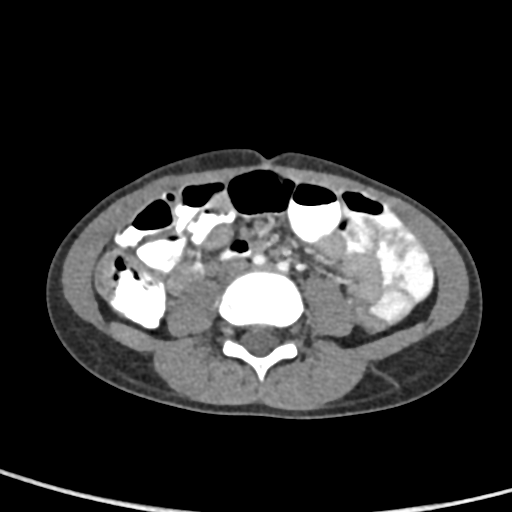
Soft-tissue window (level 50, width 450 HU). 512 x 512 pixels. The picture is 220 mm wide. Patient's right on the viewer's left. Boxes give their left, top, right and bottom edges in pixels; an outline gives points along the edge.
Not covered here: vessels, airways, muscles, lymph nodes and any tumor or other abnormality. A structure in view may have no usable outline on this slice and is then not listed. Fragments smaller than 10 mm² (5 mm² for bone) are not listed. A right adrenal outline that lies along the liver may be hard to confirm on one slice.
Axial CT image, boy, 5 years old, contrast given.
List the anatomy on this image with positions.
[{"structure": "large intestine", "location": ["outline (167, 233) (185, 235) (185, 251) (165, 283) (163, 320) (159, 327) (149, 329) (115, 314) (95, 290) (94, 275) (98, 261) (105, 252) (115, 249) (133, 252) (142, 243)", "outline (356, 306) (363, 306) (368, 314) (384, 320) (387, 325) (386, 328) (372, 334) (357, 325) (354, 322) (353, 318) (353, 311)"]},
{"structure": "small intestine", "location": ["outline (257, 167) (272, 167) (325, 185) (360, 189) (381, 200) (427, 253) (434, 273) (430, 293) (405, 318) (388, 325) (383, 317) (371, 313) (351, 295) (354, 282) (332, 259) (297, 237) (284, 217) (237, 218) (233, 225) (251, 240) (251, 254) (245, 258) (208, 261) (193, 282) (175, 297) (168, 293) (167, 283) (186, 254) (188, 236) (185, 233) (165, 231) (142, 240) (131, 250) (113, 243) (119, 229) (143, 204) (159, 194) (189, 182) (224, 178)"]},
{"structure": "bones", "location": ["outline (250, 273) (280, 274) (293, 283) (303, 307) (295, 321) (285, 326) (263, 323) (236, 325) (221, 315) (219, 306) (226, 289) (237, 278)", "outline (228, 340) (240, 345) (255, 357) (265, 357) (277, 347) (289, 343) (292, 343) (295, 346) (297, 352) (293, 357) (282, 358) (273, 363) (265, 371) (263, 378) (260, 379) (254, 367) (248, 362) (240, 357) (230, 356) (224, 353) (223, 347) (226, 341)"]},
{"structure": "skin surface", "location": ["outline (221, 149) (241, 149) (264, 156) (297, 153) (328, 160) (405, 194) (444, 221) (468, 250) (481, 288) (479, 330) (471, 351) (457, 371) (429, 393) (395, 407) (338, 417) (292, 419) (212, 414) (159, 403) (117, 388) (81, 365) (61, 342) (48, 312) (48, 273) (60, 244) (94, 206) (124, 185) (171, 162)"]}]